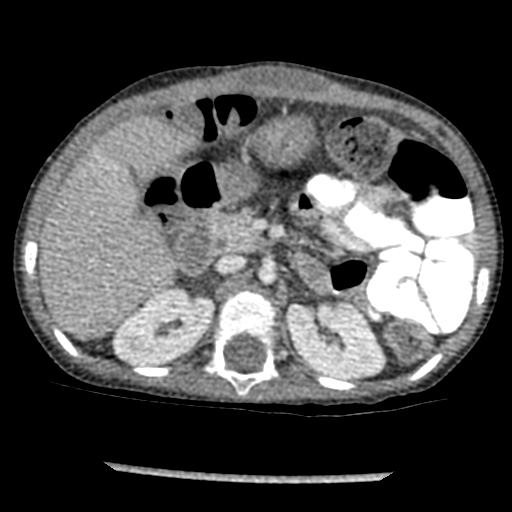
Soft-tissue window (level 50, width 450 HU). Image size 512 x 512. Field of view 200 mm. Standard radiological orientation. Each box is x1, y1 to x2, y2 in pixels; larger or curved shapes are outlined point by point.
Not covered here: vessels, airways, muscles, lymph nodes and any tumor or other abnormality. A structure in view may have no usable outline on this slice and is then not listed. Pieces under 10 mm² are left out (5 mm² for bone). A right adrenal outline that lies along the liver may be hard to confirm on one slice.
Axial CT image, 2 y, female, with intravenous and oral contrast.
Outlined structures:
Vertebral canal: outline [240, 335, 252, 336, 259, 340, 266, 348, 266, 353, 264, 357, 256, 363, 247, 367, 239, 367, 235, 365, 227, 357, 225, 352, 225, 347, 227, 343, 231, 339]. Liver at outline [144, 114, 155, 116, 189, 140, 189, 149, 182, 157, 144, 177, 131, 177, 136, 192, 136, 210, 163, 237, 177, 270, 157, 282, 105, 332, 88, 339, 75, 337, 55, 321, 44, 296, 39, 252, 46, 217, 62, 182, 87, 147, 114, 126]. Stomach at outline [290, 112, 298, 114, 306, 123, 311, 141, 305, 153, 298, 159, 284, 165, 275, 164, 262, 156, 257, 147, 257, 139, 265, 125, 273, 117]. Pancreas at outline [224, 211, 245, 214, 247, 225, 250, 230, 268, 243, 266, 248, 256, 253, 241, 253, 223, 247, 216, 239, 214, 223, 216, 217]. The duodenum is at outline [197, 158, 244, 161, 258, 177, 258, 186, 247, 196, 213, 213, 210, 232, 217, 252, 211, 263, 200, 274, 192, 277, 180, 265, 175, 242, 192, 224, 192, 216, 178, 190, 179, 171]. Small bowel: outline [403, 134, 441, 149, 461, 172, 473, 202, 475, 261, 472, 297, 465, 317, 449, 335, 442, 335, 408, 315, 390, 314, 381, 320, 372, 319, 344, 295, 326, 297, 316, 293, 296, 275, 286, 260, 294, 249, 322, 262, 344, 254, 328, 239, 288, 218, 287, 204, 294, 188, 315, 171, 359, 181, 380, 178, 389, 169]. The large bowel is at outline [172, 166, 176, 171, 175, 194, 187, 214, 188, 222, 179, 231, 173, 234, 165, 234, 141, 212, 139, 208, 139, 188, 145, 180]; outline [226, 91, 258, 97, 261, 102, 261, 114, 252, 127, 213, 149, 196, 146, 187, 132, 169, 124, 156, 114, 158, 108, 169, 103]; outline [351, 113, 371, 114, 387, 122, 394, 130, 394, 142, 389, 163, 379, 174, 370, 179, 359, 178, 338, 165, 328, 153, 325, 145, 325, 139, 331, 127, 341, 117]; outline [399, 318, 412, 320, 421, 324, 432, 337, 433, 344, 429, 353, 412, 363, 403, 362, 394, 353, 382, 333, 383, 328, 388, 323]. The right kidney is at outline [174, 285, 215, 303, 211, 320, 200, 338, 180, 356, 160, 364, 140, 365, 119, 358, 113, 347, 113, 338, 119, 326, 155, 292]. Left kidney at outline [324, 301, 344, 301, 361, 313, 385, 356, 384, 366, 376, 374, 353, 379, 333, 377, 314, 369, 298, 353, 286, 321, 288, 307, 292, 304, 305, 304, 310, 309, 317, 331, 324, 338, 334, 341, 339, 339, 339, 334, 318, 318, 317, 305]. Bone at x1=24 y1=242 x2=36 y2=273; x1=54 y1=330 x2=77 y2=355; x1=135 y1=366 x2=167 y2=376; outline [245, 291, 257, 294, 269, 303, 274, 313, 271, 320, 273, 323, 265, 333, 268, 335, 252, 334, 244, 330, 227, 339, 222, 350, 224, 369, 242, 375, 258, 373, 263, 370, 263, 365, 270, 354, 277, 375, 254, 383, 242, 395, 229, 380, 216, 371, 212, 373, 207, 371, 206, 367, 212, 365, 211, 362, 216, 350, 215, 342, 220, 329, 220, 316, 224, 305, 229, 298]; x1=319 y1=377 x2=353 y2=390; outline [437, 354, 440, 354, 441, 357, 429, 371, 416, 379, 411, 379, 411, 377, 423, 365]; x1=476 y1=268 x2=488 y2=304. The body surface (skin) is at outline [264, 60, 313, 66, 396, 88, 434, 108, 463, 135, 489, 179, 503, 232, 501, 281, 483, 332, 469, 352, 428, 389, 369, 405, 294, 407, 206, 403, 108, 389, 75, 379, 50, 358, 34, 336, 20, 307, 14, 283, 12, 256, 16, 228, 22, 205, 38, 170, 80, 120, 113, 94, 141, 78, 188, 66].